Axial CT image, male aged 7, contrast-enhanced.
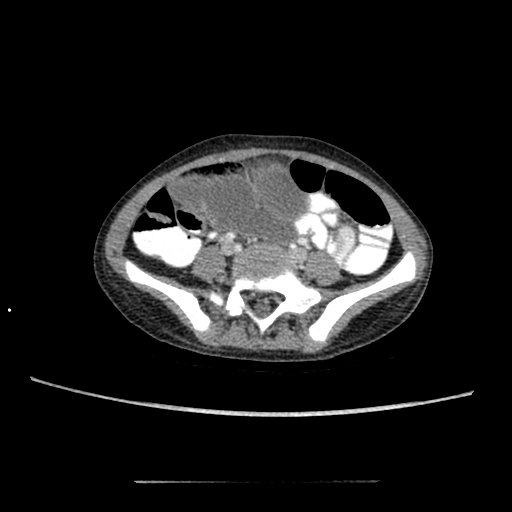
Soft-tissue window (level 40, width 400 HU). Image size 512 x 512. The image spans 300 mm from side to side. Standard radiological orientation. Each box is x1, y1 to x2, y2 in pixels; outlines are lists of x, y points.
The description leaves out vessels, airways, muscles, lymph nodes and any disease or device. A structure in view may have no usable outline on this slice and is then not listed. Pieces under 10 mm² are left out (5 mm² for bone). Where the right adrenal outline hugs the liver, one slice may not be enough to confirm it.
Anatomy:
Large intestine: outline [238, 159, 247, 162, 249, 179, 263, 204, 278, 218, 295, 224, 295, 233, 288, 244, 212, 226, 205, 231, 195, 259, 183, 267, 173, 267, 160, 259, 148, 257, 136, 248, 131, 236, 132, 226, 154, 192, 194, 168]
Urinary bladder: x1=256 y1=164 x2=306 y2=219
Small intestine: outline [293, 158, 353, 176, 381, 197, 392, 220, 393, 234, 389, 251, 380, 267, 364, 275, 344, 271, 330, 255, 300, 233, 296, 220, 307, 211, 309, 201, 290, 177, 288, 166]
Bones: outline [126, 262, 131, 263, 154, 279, 190, 293, 197, 300, 200, 310, 209, 319, 207, 328, 203, 330, 196, 329, 183, 310, 170, 297, 158, 289, 130, 279, 126, 270]; x1=211 y1=294 x2=221 y2=304; outline [287, 271, 303, 286, 315, 290, 319, 294, 320, 299, 301, 313, 284, 311, 262, 330, 255, 318, 258, 320, 266, 318, 286, 298, 278, 291, 260, 289, 254, 285, 250, 288, 240, 289, 238, 292, 244, 303, 241, 312, 236, 315, 229, 313, 226, 304, 228, 296, 237, 280, 247, 279, 257, 283, 265, 278, 273, 279, 283, 275]; outline [408, 252, 413, 256, 415, 262, 414, 276, 410, 280, 397, 283, 362, 297, 343, 312, 333, 324, 325, 339, 315, 340, 312, 338, 309, 332, 310, 327, 318, 320, 332, 300, 378, 282, 385, 277]
Skin surface: outline [226, 134, 282, 134, 322, 140, 362, 161, 406, 203, 427, 232, 432, 248, 432, 266, 419, 303, 400, 325, 378, 340, 333, 359, 249, 362, 202, 355, 164, 343, 138, 328, 114, 306, 102, 290, 93, 264, 96, 238, 106, 216, 133, 185, 163, 161, 197, 142]